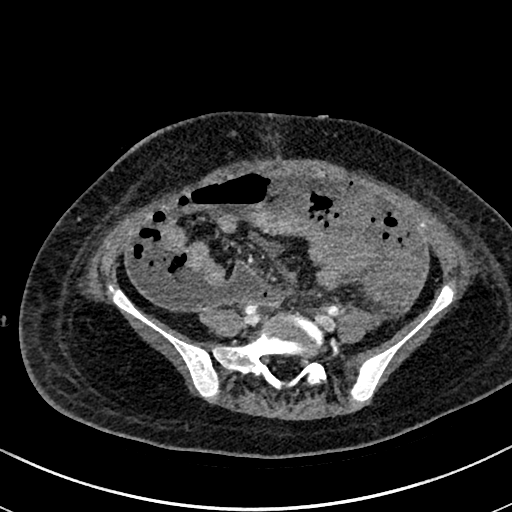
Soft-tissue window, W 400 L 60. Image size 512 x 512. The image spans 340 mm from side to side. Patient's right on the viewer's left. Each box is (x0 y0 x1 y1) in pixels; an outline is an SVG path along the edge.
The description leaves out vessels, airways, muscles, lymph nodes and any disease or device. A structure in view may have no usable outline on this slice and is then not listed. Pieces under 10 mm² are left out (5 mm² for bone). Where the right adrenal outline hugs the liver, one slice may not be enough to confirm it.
Pediatric CT, axial slice, male, 13 years old, with contrast.
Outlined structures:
Small intestine: outline M171 225H178L185 232L186 238L184 243L186 246L189 247L198 241H202L207 246L209 256L220 264L225 270V277L221 285L211 284L200 273L190 268L187 264L188 254L185 251L166 250L163 248L162 236L166 228Z; (217 214 237 232); outline M259 211L298 218L315 225L339 270L337 284L330 289H326L318 283L316 279L318 268L312 264L308 242L303 237L269 234L258 229L252 223L250 215Z; (285 272 297 283); 19.2 cm²
Bones: outline M117 290L124 295L141 315L161 330L174 338L186 344L198 347L207 353L217 380V390L213 395L205 396L196 387L185 360L168 338L141 319L122 309L114 301V293Z; outline M262 334L268 339L277 338L282 341L294 342L301 348L296 352L268 353L259 357L260 362L280 382L279 387L270 383L261 372L256 374L249 370L244 373L238 369L226 367L214 356L213 353L216 348H236L246 346L256 341Z; outline M314 362L319 364L323 368L325 373L324 379H320L319 381L311 383L308 380L310 374L307 372L295 383L291 385L289 384L300 374L306 366Z; outline M295 318L303 319L312 323L321 333V342L318 343L299 325Z; outline M445 286H447L453 293L451 301L428 319L394 352L379 377L371 395L361 401L355 399L351 392L358 380L362 365L370 358L394 346L413 330L432 309Z
Skin surface: outline M226 110L324 114L365 123L401 140L442 166L510 222L511 384L472 405L389 441L354 451L276 461L162 449L98 431L53 408L35 388L26 371L18 333L12 321L42 244L61 216L126 147L168 123Z